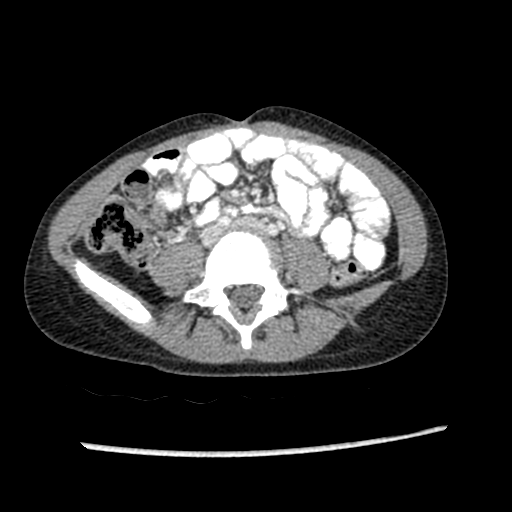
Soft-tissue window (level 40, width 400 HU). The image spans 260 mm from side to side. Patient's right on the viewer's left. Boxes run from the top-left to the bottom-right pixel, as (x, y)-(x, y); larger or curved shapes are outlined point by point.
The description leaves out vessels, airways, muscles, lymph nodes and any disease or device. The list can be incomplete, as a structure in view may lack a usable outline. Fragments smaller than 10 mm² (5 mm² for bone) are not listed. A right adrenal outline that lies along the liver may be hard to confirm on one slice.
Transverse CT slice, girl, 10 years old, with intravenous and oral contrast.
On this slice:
Large bowel: outline (138, 168) (145, 170) (149, 176) (156, 211) (168, 230) (159, 245) (159, 255) (143, 271) (129, 266) (116, 251) (94, 253) (85, 241) (86, 228) (102, 202) (121, 188) (120, 181) (128, 172); (331, 260)-(367, 286); area 15.5 cm². The small bowel is at outline (229, 128) (246, 128) (311, 142) (337, 153) (361, 171) (378, 189) (390, 209) (389, 230) (382, 239) (385, 254) (379, 267) (370, 270) (352, 253) (335, 262) (326, 253) (319, 234) (295, 238) (283, 220) (266, 215) (246, 213) (234, 217) (223, 214) (203, 227) (193, 228) (191, 221) (194, 216) (216, 196) (231, 205) (252, 203) (268, 206) (277, 200) (272, 178) (275, 160) (267, 158) (252, 166) (233, 147) (228, 159) (236, 166) (238, 175) (232, 183) (224, 185) (216, 181) (215, 192) (203, 201) (166, 209) (162, 216) (154, 193) (159, 186) (171, 184) (173, 178) (166, 168) (153, 178) (140, 165) (142, 162) (159, 150); area 46.0 cm². Bone: outline (79, 262) (84, 264) (100, 277) (135, 298) (149, 313) (149, 318) (147, 321) (137, 322) (130, 319) (108, 301) (88, 288) (82, 282) (76, 270) (76, 265); outline (235, 231) (247, 232) (261, 241) (267, 249) (269, 267) (276, 272) (279, 284) (286, 291) (285, 307) (251, 331) (251, 346) (247, 349) (242, 346) (240, 333) (225, 318) (214, 313) (212, 306) (184, 299) (189, 290) (204, 280) (203, 274) (211, 251) (223, 238) with a hole (234, 283) (256, 283) (265, 289) (260, 299) (262, 308) (249, 326) (239, 325) (228, 310) (229, 301) (222, 290). Body surface (skin) at outline (273, 106) (310, 112) (353, 132) (398, 164) (430, 200) (445, 240) (447, 291) (437, 321) (420, 342) (394, 359) (362, 369) (292, 376) (205, 377) (174, 374) (75, 351) (56, 343) (37, 326) (25, 300) (26, 262) (44, 213) (67, 185) (120, 146) (172, 120) (202, 113) (238, 118).